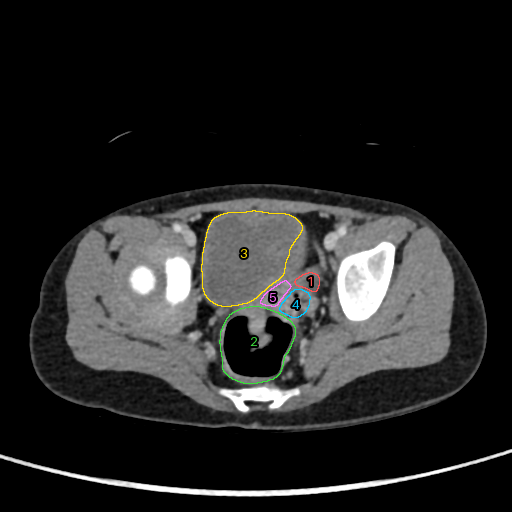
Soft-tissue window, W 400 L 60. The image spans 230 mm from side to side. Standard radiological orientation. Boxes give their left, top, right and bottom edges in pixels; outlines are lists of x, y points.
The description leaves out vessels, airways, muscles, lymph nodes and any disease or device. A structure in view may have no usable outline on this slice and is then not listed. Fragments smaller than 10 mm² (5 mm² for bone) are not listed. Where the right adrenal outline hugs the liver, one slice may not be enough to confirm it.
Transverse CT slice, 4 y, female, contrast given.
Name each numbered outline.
1: gonad (ovary)
2: rectum
3: urinary bladder
4: large intestine
5: uterus and cervix
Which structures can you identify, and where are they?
| Organ or tissue | Where |
|---|---|
| Right femoral head | left=129, top=265, right=156, bottom=294 |
| Urinary bladder | outline (252, 210) (289, 214) (301, 223) (302, 230) (289, 250) (284, 273) (278, 280) (247, 303) (217, 305) (206, 297) (202, 288) (202, 252) (208, 226) (220, 214) |
| Rectum | outline (249, 306) (260, 306) (278, 312) (295, 327) (295, 336) (284, 357) (280, 373) (273, 379) (257, 383) (237, 381) (223, 371) (219, 343) (220, 331) (229, 314) |
| Uterus and cervix | left=260, top=280, right=291, bottom=306 |
| Large intestine | left=279, top=289, right=310, bottom=317 |
| Gonad (ovary) | left=294, top=272, right=319, bottom=291 |
| Other bones | left=165, top=256, right=190, bottom=304; outline (261, 387) (265, 387) (270, 390) (278, 390) (282, 393) (298, 390) (298, 393) (291, 395) (278, 407) (275, 408) (270, 407) (270, 405) (274, 401) (272, 399) (245, 399) (243, 403) (248, 408) (246, 411) (238, 409) (234, 402) (228, 396) (221, 393) (222, 390) (232, 391) (236, 389) (241, 390); outline (384, 241) (394, 247) (393, 267) (386, 292) (377, 309) (369, 317) (364, 320) (351, 320) (344, 313) (339, 301) (337, 278) (340, 265) (348, 256) (370, 250) |
| Outer skin contour | outline (241, 183) (305, 186) (388, 200) (407, 206) (434, 223) (467, 263) (485, 311) (485, 348) (468, 382) (442, 402) (396, 417) (332, 429) (281, 433) (203, 429) (135, 419) (79, 405) (52, 392) (34, 369) (30, 355) (30, 327) (44, 276) (61, 248) (93, 221) (129, 204) (183, 190) |